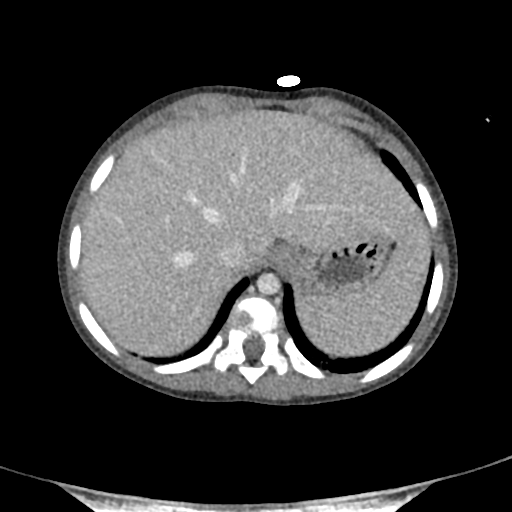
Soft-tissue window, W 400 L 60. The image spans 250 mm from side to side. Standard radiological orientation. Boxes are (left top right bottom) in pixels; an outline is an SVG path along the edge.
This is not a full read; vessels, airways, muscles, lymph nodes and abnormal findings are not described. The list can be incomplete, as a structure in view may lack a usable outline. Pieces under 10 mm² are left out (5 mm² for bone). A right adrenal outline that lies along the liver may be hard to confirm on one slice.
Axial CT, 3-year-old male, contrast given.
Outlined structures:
Spinal canal: (242 334 264 359). The right lung is at outline M244 278L248 280L247 286L235 300L225 322L212 340L207 346L199 352L192 355H186L185 353L202 337L208 329L226 294L235 284Z. Left lung at outline M287 287H289L291 291L293 314L297 321V325L305 339L319 354L320 357L318 358L314 355H311L308 358L299 349L294 340V337L288 328L286 323V317L284 314V295Z; outline M416 315L417 321L405 342L383 359H380L377 362L372 363L369 360L370 357L382 351L384 352L390 345L393 344L406 331Z; outline M385 154L394 158L403 169L411 185L414 188L416 193L415 198L406 188L402 180L384 160L383 156Z. Esophagus: (271 243 301 273). Liver at outline M233 109L273 110L310 116L340 126L360 138L410 197L427 226L431 243L420 237L401 241L369 237L345 241L312 253L285 237L277 236L260 266L232 282L196 341L164 355L132 351L99 321L82 295L79 266L84 214L123 151L134 140L173 122Z. Spleen: outline M408 239L426 242L430 255L417 303L402 329L383 346L363 354L338 356L319 348L302 326L294 294L333 296L358 291L382 274L395 249Z. The stomach is at outline M365 239L382 240L389 245L387 261L375 279L359 289L339 294L313 293L300 288L298 278L308 260L335 246Z. Skeleton: (70 228 80 265); outline M83 305L89 311L96 323L111 342L115 349V352H112L104 347L87 328L80 314V307Z; (91 158 113 190); outline M218 337L221 339L220 345L213 351L209 359L204 363L186 371L178 373H161L157 370V368L160 366L179 362L199 354L205 350Z; outline M247 298H261L273 307L276 314V323L271 331L277 337V351L287 361V368L283 373H279L270 365L253 382H250L245 377L238 364L232 363L222 370L215 363L216 357L228 345L230 332L235 329L247 331L241 346L244 356L242 365L250 368H258L262 365V356L265 349L264 339L258 331L251 329L252 317L246 311L238 308V305Z; outline M288 340H291L297 350L320 372L321 375L319 377H311L294 368L290 363L285 348L286 342Z; outline M408 346L410 348L409 353L393 369L374 379L367 381L364 379L365 376L373 368Z; (418 185 435 225); (428 266 442 310). Outer skin contour at outline M214 84L280 93L321 86L354 94L390 116L425 159L443 195L453 225L457 281L451 308L439 334L425 354L400 377L362 395L309 405H266L238 400L193 401L161 393L119 373L107 365L76 331L66 310L58 279V237L66 205L80 175L102 143L140 109L173 92Z.